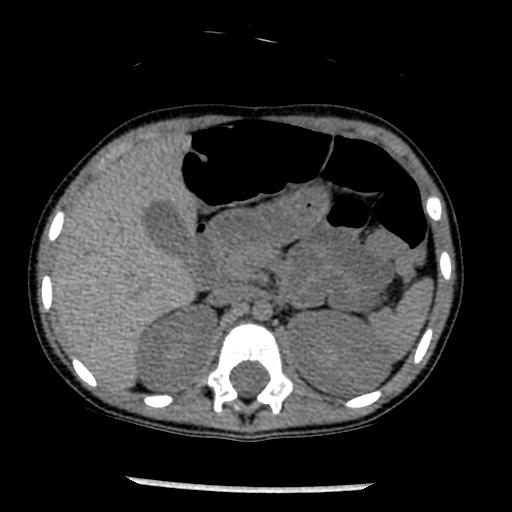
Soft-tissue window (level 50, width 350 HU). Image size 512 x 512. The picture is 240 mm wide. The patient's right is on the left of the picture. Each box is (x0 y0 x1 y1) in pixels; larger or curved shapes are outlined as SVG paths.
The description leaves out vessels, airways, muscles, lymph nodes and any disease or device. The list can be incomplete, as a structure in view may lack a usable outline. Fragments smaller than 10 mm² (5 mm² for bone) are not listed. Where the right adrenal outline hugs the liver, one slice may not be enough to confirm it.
CT, axial slice, female, 4 years old.
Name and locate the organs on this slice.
Spinal canal: (230 360 269 397). Liver: outline M171 134L189 137L179 159L178 174L195 205V226L187 222L171 199L163 196L153 197L147 202L140 222L149 242L192 277L196 294L187 303L157 314L143 327L135 341L133 384L119 389L97 378L77 357L66 339L54 295L58 242L79 197L104 169L133 148Z; 48.3 cm². The gallbladder is at outline M157 199L169 200L190 229L195 240L200 262V272L197 276L172 255L157 246L144 228L142 223L144 211L151 201Z; 5.4 cm². Spleen: outline M423 278H430L433 282L432 296L425 321L410 350L405 355L395 358L377 329L394 313L413 285Z; 5.1 cm². Stomach at outline M316 183H322L327 188L330 203L320 222L305 233L284 243H251L225 254H217L211 248L208 224L215 215L277 198Z; 11.2 cm². Pancreas: (222 244 273 279); 2.9 cm². Duodenum at outline M201 221L204 222L206 226V239L209 249L219 265L220 272L219 276L216 278H209L203 274L198 242L194 232L198 223Z; 1.7 cm². Small intestine: outline M343 193L363 198L373 220L408 252H416L428 243L425 262L407 285L404 286L399 274L391 279L383 301L393 310L376 326L347 308L328 305L295 307L284 298L280 289V272L289 248L325 220L333 199Z; 24.4 cm². Large intestine at outline M248 120H272L362 138L382 146L392 156L396 167L404 170L419 188L428 226L423 242L413 250L407 249L374 217L370 202L364 195L324 181H311L250 203L202 213L181 176L182 158L192 137L203 128Z; 36.6 cm². Right kidney: outline M193 305L207 306L218 317L217 339L205 368L180 389L155 391L146 388L139 381L136 372L141 334L158 318Z; 12.0 cm². The left kidney is at outline M310 309L349 312L371 328L387 348L392 362L390 373L382 384L357 396L338 397L316 389L297 373L287 354L285 331L294 314Z; 16.1 cm². Bones: (42 276 51 308); (49 213 63 239); (73 360 95 385); (145 395 171 407); outline M245 324L259 326L272 335L279 355L281 373L291 383V390L281 400L276 413L268 403L261 402L257 398L270 381V374L259 360L249 358L241 360L229 371L228 379L236 396L231 400L223 401L219 411L214 407L216 392L214 387L208 383V378L219 365L226 337L233 329Z; (347 392 379 407); (415 330 431 362); (427 198 440 219); (440 253 450 278). Skin surface: outline M184 104H229L252 109L290 104H337L356 108L374 114L400 130L437 173L459 229L463 254L461 302L449 338L427 378L404 401L376 421L341 433L265 441H232L169 433L122 421L99 411L68 385L44 354L28 303V257L34 231L46 203L64 177L117 126L152 110Z.